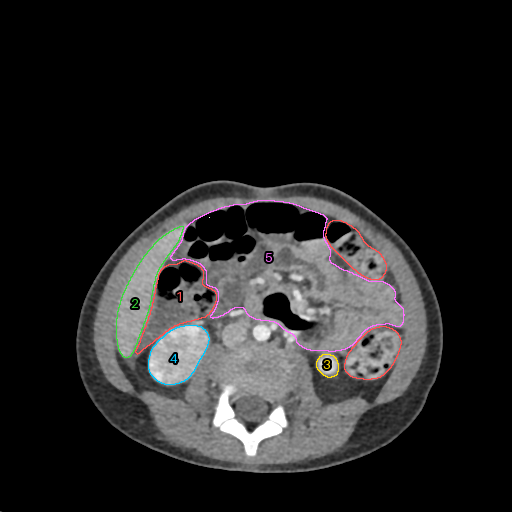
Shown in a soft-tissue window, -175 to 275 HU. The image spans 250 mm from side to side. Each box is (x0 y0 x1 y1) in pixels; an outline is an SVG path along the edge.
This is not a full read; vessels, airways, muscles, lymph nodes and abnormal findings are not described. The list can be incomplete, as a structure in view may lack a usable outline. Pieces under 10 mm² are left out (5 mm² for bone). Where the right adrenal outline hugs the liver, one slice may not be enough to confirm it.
Axial CT, girl, 5 years old, contrast given.
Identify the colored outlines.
1: large intestine
2: liver
3: left kidney
4: right kidney
5: small intestine
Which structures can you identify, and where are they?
Liver: outline M179 226H183L179 240L155 277L149 309L135 348L130 356L124 357L118 349L116 339V318L122 294L147 251L159 238Z
Large intestine: outline M183 260L201 267L202 283L216 293L215 304L205 317L175 325L137 354L135 350L150 313L158 274L164 266Z; outline M332 220H341L351 225L359 232L363 240L369 246L381 254L386 263V270L381 278L370 279L361 275L330 246L325 233L328 223Z; (344 326 401 379)
Right kidney: outline M184 325H197L205 329L209 337L207 347L194 371L187 379L175 384L161 383L149 372L148 359L150 351L167 332Z
Small intestine: outline M257 200L289 202L323 214L327 218L323 236L330 249V261L369 281L389 284L395 291V300L403 308L402 324L373 325L349 347L328 351L302 347L277 323L255 319L242 307L210 317L218 292L206 284V271L195 261L184 258L172 260L170 256L181 241L185 227L194 219L224 206Z
Left kidney: (316 354 338 377)
Skeleton: outline M227 386L232 387L227 399L229 406L234 413L233 417L249 434L268 420L269 416L275 409L281 407L283 410L286 421L285 426L278 434L260 440L257 444L254 455H248L246 453L244 444L240 439L230 433L222 431L214 424V418L217 411L216 409L220 397Z
Outer skin contour: outline M214 181L264 188L295 183L335 188L381 218L418 259L439 306L441 358L435 381L420 412L406 429L384 446L352 461L310 471L259 473L217 469L181 461L138 443L115 428L90 399L76 358L78 321L90 286L115 249L144 220L182 192Z